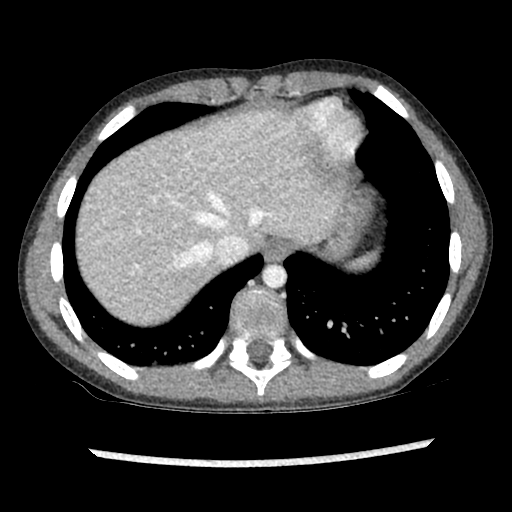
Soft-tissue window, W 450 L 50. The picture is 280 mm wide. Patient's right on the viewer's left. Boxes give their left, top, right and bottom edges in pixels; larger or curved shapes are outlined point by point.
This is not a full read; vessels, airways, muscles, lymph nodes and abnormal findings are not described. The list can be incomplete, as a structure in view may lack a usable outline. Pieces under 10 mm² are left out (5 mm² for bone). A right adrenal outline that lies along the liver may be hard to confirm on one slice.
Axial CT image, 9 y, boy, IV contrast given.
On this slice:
Spinal canal: left=246, top=339, right=271, bottom=362. Right lung at outline (165, 102) (196, 104) (207, 110) (130, 145) (93, 174) (79, 201) (73, 226) (73, 257) (86, 290) (110, 317) (123, 325) (138, 330) (156, 330) (172, 323) (222, 274) (254, 256) (259, 255) (262, 262) (258, 272) (233, 294) (227, 324) (208, 353) (194, 358) (172, 357) (165, 349) (160, 357) (131, 363) (94, 340) (70, 302) (64, 281) (64, 223) (78, 181) (99, 146) (141, 112). Left lung at outline (352, 91) (370, 94) (411, 127) (433, 165) (449, 220) (449, 272) (427, 324) (404, 349) (376, 363) (365, 364) (321, 355) (304, 343) (288, 316) (288, 271) (284, 266) (287, 258) (301, 253) (340, 276) (360, 280) (373, 274) (388, 253) (390, 202) (365, 171) (365, 145) (370, 130) (366, 113) (354, 100) with a hole (329, 317) (334, 319) (334, 326) (328, 331) (325, 323) with a hole (341, 319) (350, 325) (348, 330) (352, 337) (349, 340) (339, 332). Heart at outline (332, 94) (341, 98) (357, 113) (367, 130) (367, 134) (353, 152) (352, 166) (348, 171) (341, 171) (327, 162) (315, 137) (292, 111) (292, 108) (297, 104). Esophagus at left=264, top=240, right=288, bottom=262. Liver: outline (255, 104) (273, 104) (293, 115) (311, 134) (325, 162) (346, 177) (347, 187) (334, 221) (320, 236) (307, 243) (296, 244) (280, 237) (270, 239) (214, 274) (163, 321) (140, 325) (115, 316) (87, 286) (76, 255) (78, 216) (91, 182) (111, 161) (141, 144) (211, 116). Spleen: outline (376, 248) (379, 248) (381, 250) (379, 256) (369, 267) (359, 271) (354, 271) (348, 269) (345, 266) (345, 264). Stomach: outline (351, 182) (365, 186) (371, 191) (375, 201) (375, 208) (371, 219) (349, 254) (341, 259) (332, 259) (326, 251) (323, 238) (336, 221). The bones are at left=49, top=243, right=63, bottom=281; outline (71, 177) (75, 178) (75, 187) (69, 204) (64, 214) (60, 217) (57, 214) (57, 202) (63, 187); outline (61, 298) (63, 298) (69, 304) (79, 322) (81, 329) (80, 340) (72, 333) (61, 314) (59, 309) (59, 303); outline (129, 106) (133, 108) (133, 115) (111, 134) (103, 139) (99, 139) (98, 137) (105, 126) (116, 115); outline (99, 352) (108, 354) (134, 369) (137, 374) (137, 377) (133, 380) (127, 379) (111, 370) (98, 357); outline (221, 340) (224, 343) (224, 347) (222, 352) (214, 362) (208, 367) (200, 369) (195, 368) (193, 366) (194, 364) (209, 355) (217, 347); outline (245, 330) (249, 333) (245, 340) (247, 343) (245, 349) (248, 355) (246, 365) (248, 367) (259, 371) (270, 369) (273, 366) (270, 356) (274, 350) (273, 344) (271, 342) (276, 339) (283, 340) (283, 345) (290, 354) (288, 359) (289, 364) (269, 379) (261, 395) (258, 394) (258, 389) (255, 383) (230, 363) (231, 360) (229, 355) (233, 349) (233, 342) (237, 338) (242, 337) (245, 333); left=296, top=339, right=313, bottom=357; outline (400, 354) (404, 355) (406, 358) (404, 362) (396, 370) (385, 376) (377, 378) (370, 377) (368, 371) (371, 367); outline (378, 86) (381, 86) (387, 90) (404, 107) (407, 113) (406, 117) (399, 114) (374, 94); outline (446, 294) (448, 294) (450, 297) (450, 304) (448, 310) (435, 333) (428, 337) (427, 332) (429, 329) (430, 321) (440, 301); outline (437, 162) (440, 162) (443, 165) (452, 181) (454, 191) (454, 199) (452, 202) (447, 200) (442, 191) (436, 173); left=449, top=232, right=461, bottom=271. Skin surface at outline (306, 59) (354, 62) (394, 79) (430, 112) (473, 171) (489, 208) (492, 247) (479, 300) (460, 334) (430, 366) (393, 395) (314, 411) (204, 413) (144, 407) (112, 397) (75, 376) (45, 349) (33, 332) (22, 307) (18, 286) (20, 248) (28, 219) (46, 182) (75, 137) (111, 99) (151, 78) (198, 68) (264, 68).